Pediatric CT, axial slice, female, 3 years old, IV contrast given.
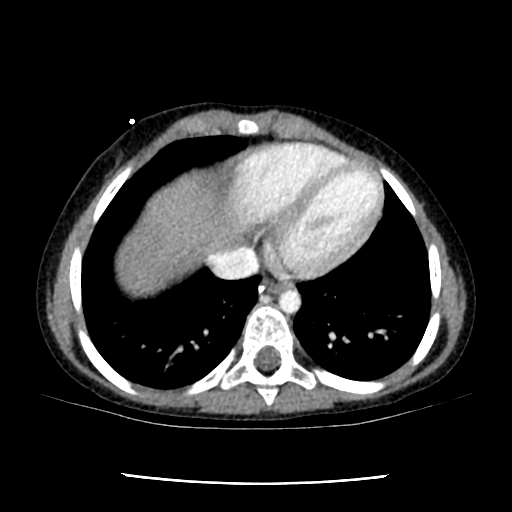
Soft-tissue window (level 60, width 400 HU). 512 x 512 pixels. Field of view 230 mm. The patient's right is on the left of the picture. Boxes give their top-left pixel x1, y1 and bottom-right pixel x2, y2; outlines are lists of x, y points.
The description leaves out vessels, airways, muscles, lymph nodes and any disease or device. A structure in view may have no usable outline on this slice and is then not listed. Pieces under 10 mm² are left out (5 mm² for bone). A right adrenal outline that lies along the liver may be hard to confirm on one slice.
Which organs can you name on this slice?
Right lung, nipple region of the right breast, liver, heart, spinal canal, esophagus, left lung and nipple region of the left breast.
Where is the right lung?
Outline [214, 136, 237, 139, 242, 146, 219, 157, 183, 167, 147, 193, 137, 208, 128, 214, 131, 218, 111, 248, 108, 282, 116, 298, 132, 307, 170, 296, 206, 272, 229, 282, 257, 278, 255, 302, 246, 313, 241, 330, 227, 353, 204, 375, 175, 385, 142, 383, 115, 369, 92, 338, 82, 297, 84, 258, 100, 219, 126, 183, 171, 144] with a hole [204, 323, 210, 329, 208, 338, 212, 342, 208, 345, 201, 336] with a hole [192, 338, 202, 347, 197, 355, 187, 341] with a hole [181, 341, 186, 344, 184, 353, 163, 373, 161, 370, 166, 357].
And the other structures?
- Nipple region of the right breast: x1=104 y1=148 x2=123 y2=179
- Liver: outline [232, 156, 235, 160, 225, 193, 224, 210, 248, 244, 209, 252, 196, 269, 153, 295, 139, 299, 126, 296, 114, 275, 114, 258, 146, 200, 179, 176]
- Heart: outline [282, 141, 308, 142, 363, 161, 377, 171, 382, 184, 381, 215, 366, 241, 338, 266, 310, 279, 274, 277, 264, 265, 260, 247, 242, 235, 226, 209, 237, 157, 251, 147]
- Spinal canal: x1=258 y1=348 x2=276 y2=370
- Esophagus: x1=258 y1=278 x2=294 y2=293
- Left lung: outline [387, 188, 392, 190, 411, 217, 423, 243, 429, 277, 429, 308, 423, 332, 404, 361, 382, 375, 358, 378, 351, 374, 350, 369, 345, 372, 341, 363, 333, 365, 333, 359, 326, 366, 311, 355, 296, 334, 294, 323, 311, 296, 302, 292, 300, 286, 309, 286, 329, 276, 366, 245, 384, 217] with a hole [327, 320, 339, 334, 346, 331, 354, 341, 353, 346, 345, 347, 356, 357, 354, 366, 360, 371, 358, 373, 348, 361, 343, 363, 321, 342, 327, 339, 324, 333, 328, 328, 325, 325] with a hole [382, 326, 400, 331, 396, 336, 391, 334, 386, 344, 378, 337, 371, 342, 365, 336, 370, 327]
- Nipple region of the left breast: x1=374 y1=146 x2=384 y2=161
- Skeleton: x1=69 y1=249 x2=81 y2=310; outline [80, 331, 82, 331, 87, 336, 97, 352, 107, 364, 129, 384, 129, 387, 134, 391, 134, 393, 127, 392, 119, 388, 103, 375, 92, 363, 83, 348, 79, 335]; outline [127, 168, 130, 169, 127, 177, 95, 221, 93, 217, 94, 212, 97, 203, 103, 193, 107, 187]; outline [263, 306, 277, 310, 284, 317, 292, 336, 291, 353, 294, 361, 313, 375, 314, 386, 308, 389, 289, 380, 271, 385, 256, 384, 246, 380, 225, 389, 221, 386, 223, 379, 221, 378, 212, 387, 197, 393, 189, 393, 197, 382, 208, 375, 232, 351, 232, 359, 224, 372, 227, 374, 240, 360, 244, 351, 243, 343, 248, 321, 252, 314] with a hole [264, 343, 274, 343, 284, 352, 283, 366, 269, 379, 262, 378, 251, 361, 252, 351]; x1=238 y1=120 x2=257 y2=132; x1=258 y1=388 x2=277 y2=404; outline [316, 370, 320, 372, 327, 372, 348, 380, 358, 382, 380, 383, 382, 384, 382, 387, 374, 392, 365, 394, 358, 394, 339, 390, 323, 383, 317, 376, 315, 372]; outline [382, 169, 389, 172, 406, 191, 414, 206, 414, 214, 406, 207, 385, 179, 381, 172]; outline [436, 313, 439, 316, 439, 321, 435, 337, 426, 354, 415, 364, 413, 362, 414, 355, 422, 340, 431, 318]; x1=429 y1=245 x2=441 y2=297
- Outer skin contour: outline [204, 102, 278, 104, 314, 110, 372, 134, 417, 172, 441, 205, 463, 245, 475, 292, 469, 338, 458, 360, 442, 378, 409, 397, 382, 407, 287, 421, 223, 422, 166, 417, 116, 405, 86, 389, 60, 366, 40, 328, 36, 290, 45, 246, 66, 201, 94, 160, 133, 124, 163, 110]